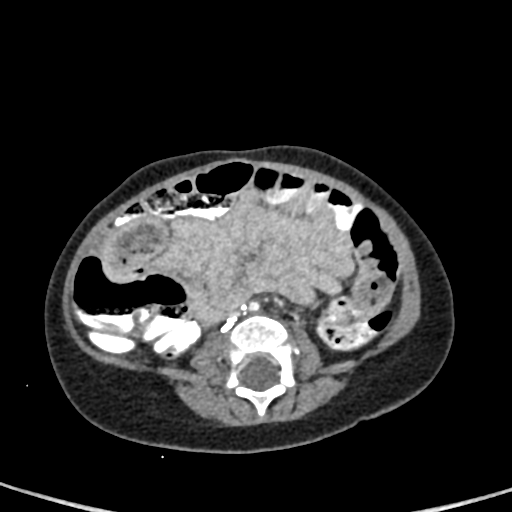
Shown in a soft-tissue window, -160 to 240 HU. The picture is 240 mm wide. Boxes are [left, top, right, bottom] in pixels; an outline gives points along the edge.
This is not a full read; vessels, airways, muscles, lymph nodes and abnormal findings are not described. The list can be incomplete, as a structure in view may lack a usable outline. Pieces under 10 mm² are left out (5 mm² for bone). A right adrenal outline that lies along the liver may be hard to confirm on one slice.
Transverse CT slice, 3 y, boy, with contrast.
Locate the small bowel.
At [89, 230, 109, 253]; outline 300,195 303,215 310,218 321,208 327,210 331,225 344,237 351,250 353,271 342,281 343,288 335,295 328,295 315,287 315,300 308,305 299,305 275,292 253,293 221,321 211,327 203,327 195,314 187,282 164,269 148,270 153,260 168,248 170,223 173,221 188,219 215,223 224,219 243,199 276,207.
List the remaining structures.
Large bowel: outline 229,160 246,160 323,180 362,200 376,212 402,257 401,272 391,301 394,315 390,323 376,337 349,352 335,351 318,337 315,326 323,310 332,300 350,290 358,264 347,239 333,225 330,211 321,206 312,216 305,215 300,193 279,205 242,198 216,221 186,217 167,221 159,215 168,227 169,241 165,249 152,258 144,273 162,271 185,282 193,314 202,331 200,339 171,360 161,358 140,341 136,341 135,347 124,354 108,353 93,346 71,307 70,283 78,259 85,253 94,253 103,262 106,240 114,231 155,215 148,213 112,227 116,216 131,201
Bone: [227, 372, 238, 387]; outline 254,316 272,319 286,331 287,337 281,345 289,345 291,348 289,356 294,382 293,385 286,386 283,393 274,397 268,403 262,415 258,413 251,400 236,393 236,388 245,387 262,392 279,384 281,382 281,365 268,351 247,352 235,364 231,358 231,352 238,349 231,339 233,330 239,324
Body surface (skin): outline 282,145 319,150 356,168 389,193 430,241 447,276 454,311 449,351 434,378 415,397 379,417 319,441 273,451 208,454 161,449 123,439 91,423 74,407 58,381 48,353 44,328 48,284 77,226 125,179 158,160 193,152 239,153